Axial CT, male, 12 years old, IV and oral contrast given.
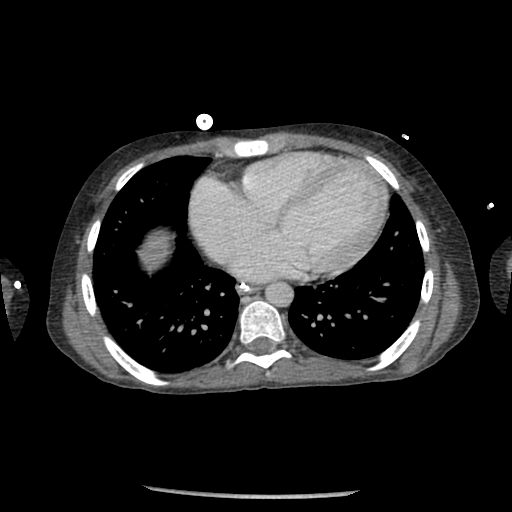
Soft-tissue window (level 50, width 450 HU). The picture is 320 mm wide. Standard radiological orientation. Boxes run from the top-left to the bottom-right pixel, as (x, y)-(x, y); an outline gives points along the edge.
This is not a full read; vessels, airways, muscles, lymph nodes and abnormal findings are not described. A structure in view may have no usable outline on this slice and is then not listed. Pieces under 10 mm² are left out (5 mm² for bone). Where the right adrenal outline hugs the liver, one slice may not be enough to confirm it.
On this slice:
- Right lung: outline (175, 156) (209, 159) (189, 190) (185, 236) (205, 266) (221, 270) (235, 281) (233, 288) (238, 303) (231, 336) (216, 356) (189, 369) (165, 372) (137, 361) (110, 332) (96, 300) (93, 267) (100, 228) (116, 195) (142, 169) with a hole (160, 223) (170, 224) (178, 232) (176, 250) (169, 267) (150, 279) (137, 268) (133, 250) (144, 232)
- Liver: (138, 230)-(172, 271)
- Heart: outline (296, 151) (353, 156) (369, 164) (384, 179) (387, 209) (367, 251) (336, 275) (312, 282) (258, 282) (232, 275) (207, 260) (198, 249) (190, 226) (190, 200) (196, 181) (218, 166)
- Esophagus: (237, 282)-(260, 294)
- Spinal canal: (251, 336)-(272, 352)
- Left lung: outline (394, 195) (407, 209) (421, 248) (423, 275) (415, 310) (399, 336) (374, 355) (348, 359) (320, 353) (295, 333) (288, 320) (295, 290) (302, 286) (315, 290) (353, 268) (382, 234) (390, 217) (390, 202) with a hole (370, 295) (387, 299) (383, 303) (376, 302) with a hole (318, 313) (324, 319) (312, 328) (310, 323)
- Bones: (81, 275)-(95, 314); (87, 221)-(99, 250); outline (105, 338) (110, 339) (131, 359) (151, 371) (156, 379) (165, 383) (160, 385) (147, 383) (130, 373) (110, 353) (106, 346) (104, 340); outline (139, 164) (141, 164) (141, 166) (120, 188) (117, 189) (116, 184) (120, 177) (128, 170); (234, 140)-(267, 156); outline (279, 350) (284, 350) (289, 353) (290, 356) (282, 356) (276, 359) (265, 368) (247, 360) (243, 360) (237, 363) (235, 362) (243, 353) (249, 353) (255, 356) (262, 356) (272, 354); (240, 302)-(284, 343); outline (368, 156) (382, 163) (391, 172) (398, 185) (396, 188) (385, 179) (368, 161) (366, 158); outline (416, 321) (419, 323) (418, 329) (408, 346) (393, 361) (387, 365) (377, 369) (371, 369) (381, 361) (381, 355); (416, 221)-(428, 250); (421, 270)-(433, 301)
- Skin surface: (1, 260)-(29, 326); outline (309, 122) (365, 128) (403, 145) (432, 177) (450, 204) (481, 274) (495, 250) (510, 240) (510, 296) (502, 303) (485, 296) (468, 331) (439, 360) (414, 375) (391, 381) (177, 395) (108, 383) (83, 369) (58, 348) (46, 324) (56, 247) (78, 192) (106, 158) (130, 142) (165, 132) (238, 131)